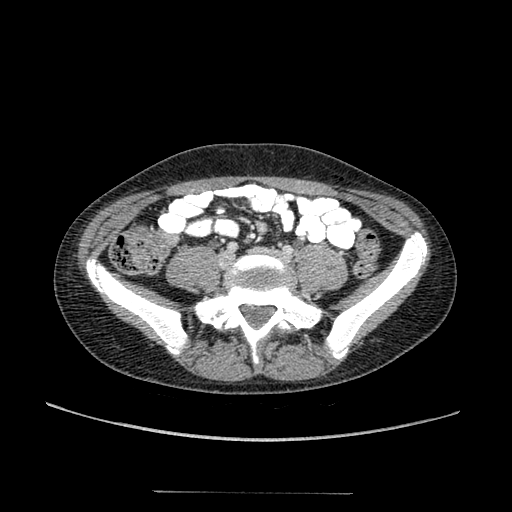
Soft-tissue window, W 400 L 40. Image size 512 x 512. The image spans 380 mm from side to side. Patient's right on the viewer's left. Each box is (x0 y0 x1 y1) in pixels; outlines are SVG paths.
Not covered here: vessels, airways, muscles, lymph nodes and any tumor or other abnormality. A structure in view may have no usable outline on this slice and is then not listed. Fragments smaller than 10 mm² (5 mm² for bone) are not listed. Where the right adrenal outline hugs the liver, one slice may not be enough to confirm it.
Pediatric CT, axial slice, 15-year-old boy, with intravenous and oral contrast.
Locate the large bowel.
At (108 218 164 275); (353 226 381 279).
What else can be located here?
- Small bowel: outline M245 184L268 186L303 197H333L359 218L361 225L355 231L349 248L327 240H300L282 228L276 213H260L241 197H236L223 216L240 223L237 239L222 235H186L167 251L153 240L156 221L170 201L185 195Z; (255 219 270 241)
- Bone: outline M93 259L97 266L103 267L125 288L156 305L176 311L179 314L181 328L186 336L184 343L178 348V353H172L167 348L168 344L146 321L113 301L97 288L88 275L86 268L87 262Z; outline M233 285L256 291L284 286L293 296L320 310L319 318L310 327L297 328L287 320L288 328H283L276 323L256 341V363L253 359L252 346L239 324L227 328L224 321L217 328L211 323L202 321L196 312L198 303L226 296Z with a hole M242 303L272 304L277 307V310L264 325L255 330L248 325L238 309Z; outline M254 254L274 257L282 263L283 267L280 270L274 266L270 267L260 265L243 270L236 268L235 273L232 271L235 267L234 264L238 260L244 256Z; outline M416 232L421 235L426 244V254L422 257L423 261L417 273L365 319L346 346L345 354L340 358L334 357L327 338L335 319L342 312L369 295L389 275L397 263L406 241Z
- Body surface (skin): outline M212 144H289L309 148L350 164L420 202L443 230L455 262L453 301L440 325L419 344L375 371L343 383L292 393L234 396L184 391L128 377L97 360L70 330L56 300L54 268L66 232L91 203L120 183L165 158Z